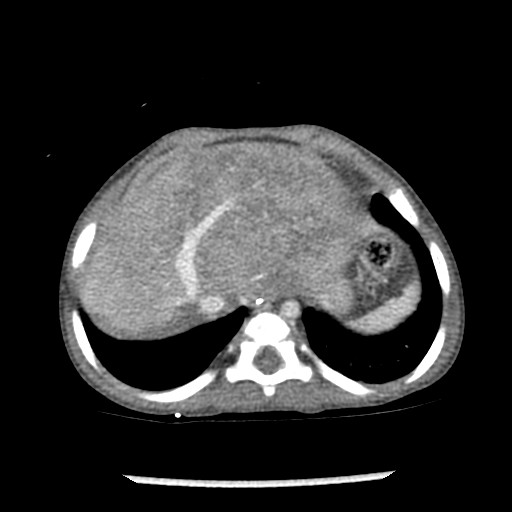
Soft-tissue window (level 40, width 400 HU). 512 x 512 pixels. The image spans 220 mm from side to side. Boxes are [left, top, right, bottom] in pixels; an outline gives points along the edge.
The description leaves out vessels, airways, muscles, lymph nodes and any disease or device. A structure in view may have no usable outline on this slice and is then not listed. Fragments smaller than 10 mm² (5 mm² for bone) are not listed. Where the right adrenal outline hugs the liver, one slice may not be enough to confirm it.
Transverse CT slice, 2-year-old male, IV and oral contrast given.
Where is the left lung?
Outline 376,194 386,198 414,228 429,252 441,291 441,317 429,348 409,372 382,383 368,383 334,369 314,352 302,314 305,309 312,308 327,314 353,333 374,336 395,329 418,308 422,299 422,279 416,258 410,245 374,215 372,198; 15.9 cm².
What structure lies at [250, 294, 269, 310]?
Esophagus.
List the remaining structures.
- Right lung: outline 240,307 244,307 247,314 235,334 210,363 196,377 168,389 142,389 113,375 97,357 83,321 85,315 100,331 117,340 150,341 175,336 213,322; 12.1 cm²
- Liver: outline 241,141 292,144 309,149 340,177 357,204 357,240 339,274 327,283 263,287 242,297 229,311 166,336 124,339 99,327 87,312 84,302 84,273 92,245 120,197 148,170 180,148 192,144; 72.1 cm²
- Spinal canal: [254, 348, 281, 372]
- Stomach: [315, 277, 354, 315]; 2.0 cm²
- Spleen: outline 416,278 419,278 421,284 419,298 413,311 403,320 388,329 369,334 355,331 344,323 349,320 360,318 388,300 399,296; 3.2 cm²
- Large intestine: [358, 225, 400, 281]; 3.3 cm²
- Bones: [72, 223, 95, 267]; [73, 313, 95, 366]; outline 204,374 209,374 212,376 210,381 196,392 181,400 157,401 145,397 146,395 170,392 188,384; outline 262,313 274,314 285,323 289,331 283,339 293,343 297,360 302,366 311,370 311,375 306,381 299,378 289,378 274,384 273,392 270,395 265,393 262,384 252,379 230,381 226,375 227,370 233,368 239,360 241,344 244,341 252,342 254,340 245,332 246,326 253,318 with a hole 265,344 273,345 285,361 285,366 271,375 264,375 251,364 256,350; [228, 345, 234, 351]; outline 302,346 305,346 308,350 310,350 321,363 346,378 359,384 369,391 363,394 355,394 340,387 326,378 323,375 321,368 308,355 306,352 307,351 305,349 302,349; [389, 189, 417, 224]; outline 441,329 443,329 444,335 443,343 436,358 421,375 411,381 408,381 408,379 413,375 427,354; [430, 243, 449, 292]
- Skin surface: outline 288,124 321,126 360,144 386,162 429,211 453,257 463,298 463,333 453,362 426,387 388,403 359,409 319,413 218,413 204,417 184,413 156,415 129,409 105,397 74,365 64,341 58,309 64,253 70,233 88,201 127,160 176,130 196,126 239,129